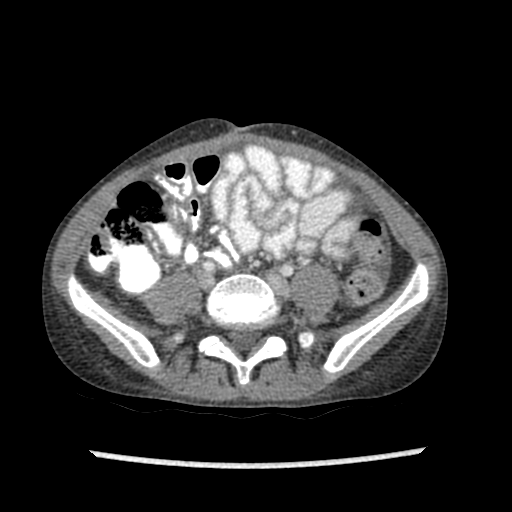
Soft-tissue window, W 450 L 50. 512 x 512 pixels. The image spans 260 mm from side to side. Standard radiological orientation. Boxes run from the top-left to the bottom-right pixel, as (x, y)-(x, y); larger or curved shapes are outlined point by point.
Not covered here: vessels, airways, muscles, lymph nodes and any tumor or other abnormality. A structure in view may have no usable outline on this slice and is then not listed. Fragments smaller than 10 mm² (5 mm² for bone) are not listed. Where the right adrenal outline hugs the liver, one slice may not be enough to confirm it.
Axial CT, female, 9 years old, IV and oral contrast given.
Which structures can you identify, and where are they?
Small intestine: outline (246, 142) (317, 162) (339, 173) (340, 183) (355, 193) (353, 210) (361, 214) (350, 233) (354, 254) (350, 263) (340, 263) (321, 253) (310, 262) (301, 264) (292, 253) (276, 260) (264, 250) (249, 253) (225, 270) (208, 258) (180, 266) (162, 262) (144, 228) (149, 224) (171, 222) (173, 217) (165, 193) (150, 174) (173, 160) (207, 152) (238, 150). Large intestine at outline (137, 178) (145, 178) (163, 194) (171, 219) (143, 225) (143, 235) (162, 266) (162, 273) (144, 289) (127, 293) (120, 289) (113, 266) (108, 276) (100, 277) (86, 265) (82, 252) (116, 193); outline (367, 216) (376, 218) (385, 228) (384, 263) (379, 271) (382, 291) (380, 296) (373, 301) (357, 305) (346, 295) (344, 285) (358, 259) (353, 240) (354, 229) (357, 223). Bones at outline (72, 279) (80, 285) (93, 302) (122, 323) (142, 334) (151, 344) (159, 360) (158, 363) (151, 367) (143, 365) (108, 329) (79, 311) (74, 306) (68, 290) (68, 281); outline (209, 336) (217, 337) (242, 362) (245, 362) (253, 356) (264, 345) (267, 339) (272, 336) (283, 340) (285, 344) (285, 350) (279, 356) (267, 357) (257, 362) (249, 371) (248, 381) (242, 384) (240, 383) (238, 377) (238, 371) (231, 362) (221, 357) (208, 355) (203, 351) (200, 351) (200, 342); outline (239, 274) (260, 277) (268, 284) (274, 297) (273, 302) (277, 307) (273, 315) (259, 322) (224, 323) (210, 314) (208, 311) (208, 299) (212, 290) (226, 276); (300, 334)-(313, 346); outline (419, 264) (425, 267) (428, 276) (428, 289) (425, 298) (387, 323) (367, 340) (341, 369) (334, 372) (325, 369) (324, 365) (336, 342) (344, 335) (384, 312) (402, 294). Skin surface: outline (209, 118) (238, 124) (283, 123) (314, 132) (371, 168) (425, 221) (443, 255) (448, 300) (439, 348) (430, 365) (414, 382) (384, 397) (305, 408) (199, 407) (104, 391) (76, 376) (61, 361) (48, 338) (42, 308) (43, 266) (57, 227) (89, 189) (128, 157) (185, 124).